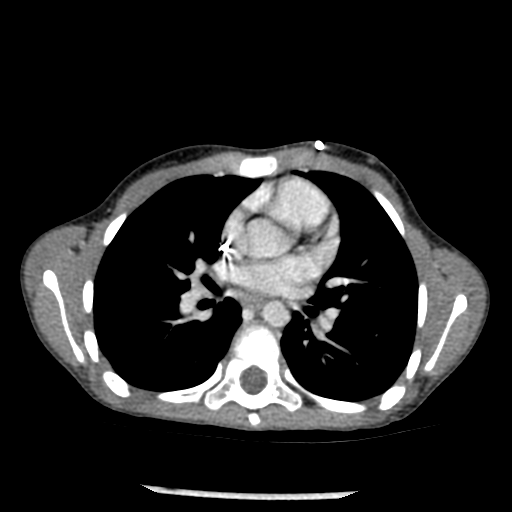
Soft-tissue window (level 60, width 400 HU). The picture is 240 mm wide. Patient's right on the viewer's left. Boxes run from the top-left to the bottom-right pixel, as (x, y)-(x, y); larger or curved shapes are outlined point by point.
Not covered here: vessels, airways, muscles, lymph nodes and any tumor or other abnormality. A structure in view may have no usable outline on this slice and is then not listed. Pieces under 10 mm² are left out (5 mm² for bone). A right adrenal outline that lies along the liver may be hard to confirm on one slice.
Transverse CT slice, 7-year-old girl, with intravenous and oral contrast.
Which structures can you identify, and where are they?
Right lung: outline (199, 175) (215, 178) (238, 176) (258, 183) (225, 219) (216, 258) (208, 261) (198, 256) (190, 273) (173, 271) (180, 280) (189, 282) (189, 288) (179, 296) (179, 316) (173, 323) (204, 322) (212, 316) (213, 309) (201, 309) (199, 302) (213, 299) (218, 303) (225, 298) (231, 298) (238, 304) (241, 321) (227, 350) (205, 380) (190, 387) (165, 391) (138, 387) (114, 369) (98, 343) (94, 326) (96, 274) (108, 246) (136, 209) (168, 184); (204, 278)-(221, 295)
Heart: outline (289, 174) (309, 181) (327, 198) (338, 223) (338, 244) (323, 274) (299, 295) (284, 298) (262, 295) (237, 284) (230, 270) (223, 237) (229, 217) (256, 187)
Spinal canal: outline (252, 365) (261, 368) (269, 378) (269, 386) (266, 390) (262, 392) (246, 393) (241, 389) (238, 384) (240, 375) (244, 370)
Esophagus: (242, 297)-(263, 309)
Left lung: outline (314, 171) (344, 176) (366, 189) (399, 233) (415, 268) (417, 312) (409, 357) (390, 386) (364, 399) (335, 399) (310, 391) (293, 375) (282, 352) (282, 335) (294, 313) (300, 313) (308, 321) (311, 332) (321, 342) (328, 340) (326, 335) (340, 314) (340, 309) (335, 306) (321, 309) (313, 317) (304, 312) (336, 259) (341, 242) (340, 217) (336, 207) (328, 195) (307, 177) with a hole (337, 275) (351, 281) (334, 288) (323, 285)
Bones: outline (46, 270) (52, 271) (56, 277) (60, 295) (63, 301) (63, 308) (67, 326) (73, 340) (81, 350) (83, 355) (83, 361) (79, 361) (73, 351) (66, 331) (64, 329) (64, 325) (62, 323) (60, 307) (56, 296) (43, 282) (43, 274); (83, 280)-(92, 312); (84, 331)-(98, 361); (103, 214)-(125, 244); (103, 371)-(128, 396); outline (219, 364) (221, 364) (222, 367) (220, 378) (214, 384) (206, 389) (196, 401) (171, 402) (163, 400) (159, 397) (160, 394) (163, 393) (186, 390) (202, 384) (214, 374); outline (256, 326) (263, 328) (274, 337) (279, 352) (277, 362) (280, 379) (299, 396) (301, 401) (299, 407) (290, 411) (280, 403) (271, 402) (263, 407) (249, 408) (231, 399) (217, 409) (211, 409) (205, 403) (206, 394) (223, 380) (228, 364) (236, 357) (235, 348) (242, 335) (247, 329) with a hole (252, 364) (267, 373) (268, 381) (267, 385) (255, 395) (246, 393) (239, 385) (241, 371); outline (269, 156) (273, 157) (276, 161) (276, 168) (271, 173) (258, 176) (248, 176) (239, 173) (239, 166) (242, 160) (246, 158) (263, 158); (248, 414)-(259, 425); (284, 370)-(298, 386); outline (310, 394) (331, 400) (359, 404) (364, 408) (359, 412) (335, 412) (326, 409); outline (376, 192) (380, 193) (396, 211) (403, 225) (403, 234) (399, 231) (376, 197); (380, 386)-(404, 409); (406, 350)-(420, 378); (418, 284)-(427, 326); outline (459, 294) (465, 296) (467, 303) (466, 308) (454, 319) (450, 325) (445, 336) (444, 342) (432, 368) (426, 370) (425, 365) (433, 355) (440, 341) (452, 312) (455, 299)
Skin surface: outline (302, 141) (344, 144) (380, 160) (397, 177) (427, 224) (481, 272) (488, 289) (488, 310) (483, 327) (464, 359) (406, 417) (383, 427) (354, 432) (246, 432) (189, 425) (126, 415) (90, 396) (47, 350) (30, 321) (20, 282) (22, 261) (30, 245) (51, 228) (92, 209) (133, 170) (166, 152) (203, 144) (262, 148)